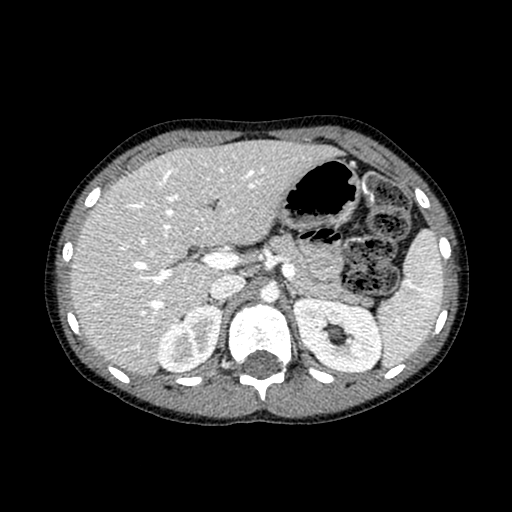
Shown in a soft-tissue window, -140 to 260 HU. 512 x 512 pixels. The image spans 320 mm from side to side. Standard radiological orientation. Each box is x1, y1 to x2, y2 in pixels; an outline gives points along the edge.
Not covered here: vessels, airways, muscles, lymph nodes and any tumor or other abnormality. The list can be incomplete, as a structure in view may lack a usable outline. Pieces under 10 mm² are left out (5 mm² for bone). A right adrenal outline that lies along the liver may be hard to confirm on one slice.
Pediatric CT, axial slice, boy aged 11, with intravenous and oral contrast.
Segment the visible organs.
Spinal canal at outline [257, 353, 271, 354, 276, 358, 278, 367, 275, 372, 271, 373, 264, 378, 259, 378, 250, 375, 245, 370, 245, 366, 248, 359]. The liver is at outline [252, 140, 323, 144, 341, 150, 344, 155, 322, 160, 300, 172, 281, 193, 270, 226, 258, 240, 249, 244, 226, 243, 190, 249, 189, 257, 194, 262, 219, 268, 221, 274, 212, 281, 203, 303, 175, 317, 161, 331, 155, 345, 156, 370, 153, 373, 139, 375, 110, 362, 86, 338, 71, 296, 78, 241, 92, 210, 118, 181, 166, 152]. Spleen at outline [424, 229, 432, 231, 440, 261, 441, 295, 437, 313, 427, 335, 415, 351, 396, 365, 383, 367, 384, 339, 378, 311, 405, 279, 404, 262, 415, 237]. Stomach: outline [334, 159, 346, 163, 359, 176, 359, 200, 351, 216, 333, 228, 321, 226, 296, 229, 281, 223, 278, 219, 278, 209, 293, 182, 308, 169]. Pancreas at outline [289, 233, 301, 251, 309, 272, 315, 279, 324, 283, 335, 284, 366, 296, 373, 301, 373, 305, 366, 307, 342, 299, 321, 298, 300, 293, 290, 280, 296, 274, 296, 267, 290, 261, 286, 260, 281, 253, 276, 253, 268, 243, 268, 240, 272, 237]. The small intestine is at outline [321, 228, 339, 230, 343, 235, 340, 248, 344, 260, 344, 267, 340, 284, 318, 279, 312, 273, 306, 257, 296, 241, 295, 237, 298, 232]. Large intestine: outline [368, 170, 389, 178, 411, 198, 410, 231, 398, 243, 398, 251, 391, 262, 399, 270, 398, 283, 392, 292, 382, 295, 368, 295, 343, 285, 346, 270, 343, 243, 372, 233, 366, 223, 370, 208, 366, 204, 362, 185, 362, 175]. Right kidney: outline [204, 306, 214, 306, 220, 312, 219, 328, 211, 354, 203, 362, 190, 369, 178, 372, 166, 369, 159, 360, 159, 346, 163, 335, 179, 318]. Left kidney: outline [304, 298, 358, 306, 370, 313, 379, 333, 380, 351, 369, 369, 357, 372, 341, 371, 318, 359, 303, 341, 294, 312, 295, 301]. The skeleton is at x1=62 y1=242 x2=72 y2=261; x1=67 y1=313 x2=78 y2=333; x1=85 y1=188 x2=99 y2=206; x1=108 y1=366 x2=129 y2=383; x1=176 y1=377 x2=201 y2=385; outline [258, 304, 277, 310, 285, 319, 290, 338, 290, 358, 285, 364, 275, 354, 266, 349, 256, 349, 250, 352, 241, 362, 237, 361, 232, 355, 229, 345, 229, 331, 232, 321, 244, 308, 254, 307]; outline [284, 368, 287, 372, 284, 375, 283, 381, 279, 383, 274, 382, 270, 384, 266, 388, 263, 399, 261, 398, 259, 392, 252, 385, 242, 384, 240, 382, 241, 375, 249, 375, 256, 379, 263, 380, 274, 374, 279, 373]; x1=310 y1=368 x2=333 y2=383; x1=384 y1=364 x2=404 y2=378; x1=415 y1=188 x2=429 y2=207; x1=435 y1=310 x2=447 y2=333; x1=439 y1=237 x2=450 y2=258. Outer skin contour: outline [316, 114, 346, 116, 380, 131, 433, 179, 455, 213, 467, 252, 469, 290, 459, 330, 439, 364, 412, 387, 376, 407, 335, 421, 308, 425, 266, 422, 198, 425, 171, 421, 129, 405, 82, 375, 67, 357, 54, 332, 44, 296, 44, 272, 50, 239, 64, 205, 81, 181, 124, 140, 161, 122, 183, 118, 276, 120].